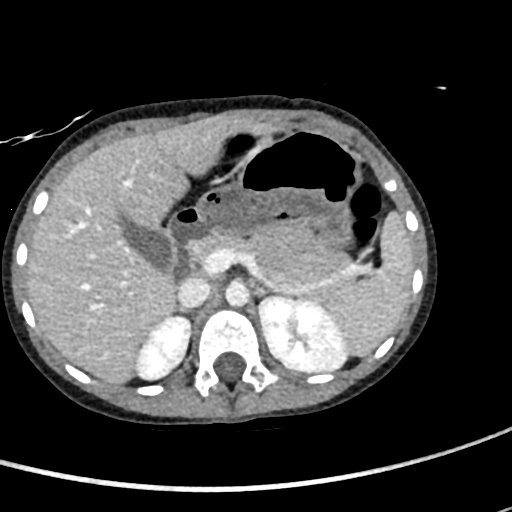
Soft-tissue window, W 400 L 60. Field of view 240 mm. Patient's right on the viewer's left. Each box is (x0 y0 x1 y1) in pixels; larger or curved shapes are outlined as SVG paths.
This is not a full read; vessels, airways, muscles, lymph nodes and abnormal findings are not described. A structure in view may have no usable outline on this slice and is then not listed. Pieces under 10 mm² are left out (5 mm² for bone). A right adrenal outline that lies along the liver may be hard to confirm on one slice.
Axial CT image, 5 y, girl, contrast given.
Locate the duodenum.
Outline M187 207H196L201 211L209 222L210 232L205 237L192 238L186 243L190 270L183 280L176 281L173 269L178 264V252L176 243L169 232L168 224L171 217L176 212Z.
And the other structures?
Spinal canal: (213 352 245 382)
Liver: outline M216 117L244 118L280 129L265 136L248 132L230 136L210 171L204 176L191 178L188 189L169 211L161 227L134 218L123 207L114 211L115 223L128 248L173 284L174 307L141 342L134 358L132 375L122 383L106 381L67 359L49 339L34 314L28 288V259L36 230L58 185L95 151L120 140Z
Gallbladder: outline M118 210H124L136 222L155 228L165 233L172 240L176 253V264L171 268V274L164 275L159 272L129 246L116 219V212Z
Spleen: outline M392 210L399 214L411 248L412 275L407 302L390 334L367 355L354 356L350 354L333 312L350 299L361 280L381 272V232Z
Stomach: outline M299 131L330 137L359 163L360 178L347 200L353 218L350 232L355 245L346 249H326L306 226L298 223L275 224L249 234L213 232L210 220L197 204L198 200L220 186L239 181L247 163L258 152Z
Pancreas: outline M215 234L231 235L251 239L255 242V247L251 251L230 247H219L208 253L200 265H196L192 261L190 256L188 248L189 243L195 240H202L208 238Z; outline M339 252H344L349 255L351 262L344 269L334 275L324 280L311 283H277L266 276L256 265L255 261V257L259 254L283 266L309 267L320 264Z; outline M354 276L357 279L356 288L354 292L337 307L330 308L324 305L316 298L306 295L308 292L333 282L346 280Z
Small intestine: (252 225 332 266)
Large intestine: (176 197 187 208); outline M242 134H249L254 136L256 138L254 145L246 152L230 171L225 174L218 173L216 171V167L227 141L235 136Z; (349 181 382 245)
Right kidney: outline M170 316L186 318L191 324V333L185 356L181 363L166 376L155 381H146L136 372V358L151 331L161 321Z
Left kidney: outline M274 294L294 299L309 298L329 313L347 348V358L339 369L324 373H305L288 369L273 357L264 337L258 305L266 296Z
Skeleton: (16 244 27 264); (22 302 34 326); (33 192 48 213); (66 365 90 383); (138 385 162 395); outline M225 310L236 312L248 320L257 340L260 362L277 379L257 391L252 383L242 379L247 365L245 359L239 353L227 350L220 353L213 361L212 367L218 380L208 388V394L204 396L195 385L200 361V339L208 320L214 314Z; (308 374 332 383); (375 338 393 357); (385 180 396 190); (406 211 418 230); (412 270 422 293)
Outer skin contour: outline M254 94L307 98L345 110L377 136L407 173L427 209L437 257L434 298L420 334L397 364L377 382L342 403L314 413L236 424L150 425L107 417L78 405L60 392L32 363L1 306V239L20 200L60 142L74 129L97 116L155 102Z